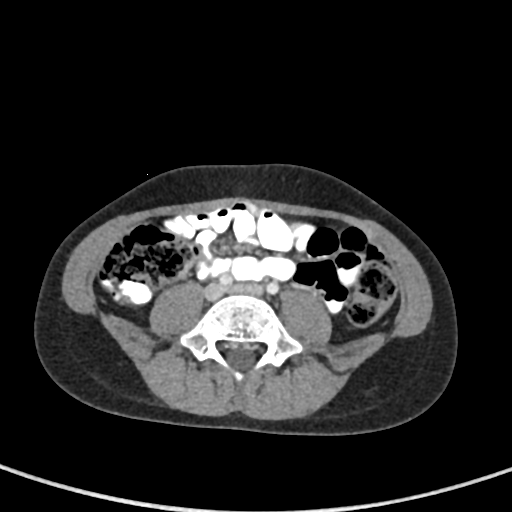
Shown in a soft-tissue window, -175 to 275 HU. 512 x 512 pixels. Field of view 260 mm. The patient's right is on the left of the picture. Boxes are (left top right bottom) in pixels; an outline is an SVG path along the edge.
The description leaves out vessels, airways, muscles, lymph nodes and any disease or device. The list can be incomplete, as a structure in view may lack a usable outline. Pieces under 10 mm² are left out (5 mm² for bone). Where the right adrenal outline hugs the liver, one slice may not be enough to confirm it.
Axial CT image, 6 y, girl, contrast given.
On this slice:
The small intestine is at outline M237 199L248 200L258 208H271L292 220H319L342 228L353 224L384 253L393 269L373 259L364 262L355 276L344 308L337 314H332L313 292L275 279L240 281L223 272L201 281L196 277V264L203 253L202 244L164 227L163 221L175 215L227 207Z. Large intestine at outline M145 220H152L186 240L197 242L201 246V254L183 279L158 290L141 307L129 309L118 305L103 292L95 270L109 245L124 230Z; (345 261 398 329). Bones at outline M237 295L251 296L267 304L288 335L301 345V350L289 355L278 366L266 363L257 368L256 365L268 349L265 342L218 339L214 345L227 366L213 358L199 360L189 347L181 343V337L191 331L217 302Z. Skin surface at outline M266 163L304 166L344 181L401 220L433 253L449 283L457 323L453 370L433 404L409 421L378 431L350 435H289L134 419L96 409L63 390L42 365L34 339V317L40 287L63 240L96 211L163 172L197 165Z.